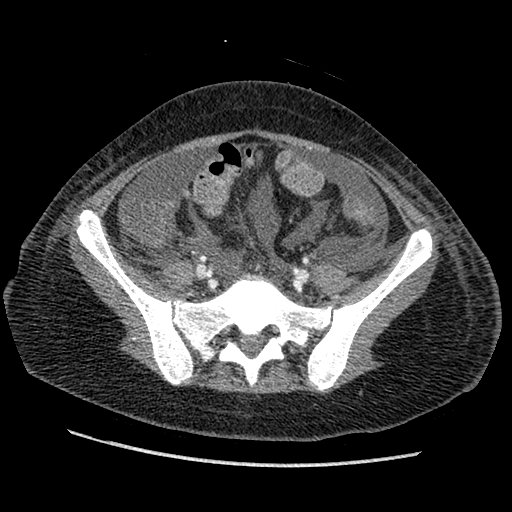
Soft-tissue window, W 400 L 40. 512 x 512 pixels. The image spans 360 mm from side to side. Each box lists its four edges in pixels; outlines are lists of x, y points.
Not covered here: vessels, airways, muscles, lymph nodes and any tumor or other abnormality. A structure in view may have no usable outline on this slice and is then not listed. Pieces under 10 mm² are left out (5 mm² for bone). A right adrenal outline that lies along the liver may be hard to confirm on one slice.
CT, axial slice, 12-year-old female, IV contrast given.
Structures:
- Large intestine: left=117, top=202, right=172, bottom=248; outline (225, 142) (254, 144) (259, 150) (259, 157) (253, 165) (246, 168) (233, 180) (226, 206) (218, 214) (215, 214) (205, 211) (196, 204) (191, 194) (191, 184) (195, 174) (209, 154) (216, 146); left=274, top=151, right=323, bottom=196; left=344, top=198, right=374, bottom=231; about 35.5 cm² on this slice
- Skeleton: outline (84, 210) (89, 210) (99, 219) (109, 249) (128, 278) (148, 295) (163, 302) (170, 301) (172, 319) (176, 315) (174, 302) (200, 304) (212, 300) (241, 279) (268, 282) (287, 299) (305, 308) (325, 310) (330, 306) (329, 322) (319, 328) (304, 326) (302, 329) (307, 335) (303, 344) (284, 340) (273, 323) (257, 332) (246, 333) (233, 322) (204, 343) (212, 354) (206, 358) (173, 321) (173, 328) (189, 353) (191, 374) (176, 384) (172, 383) (154, 357) (150, 332) (141, 312) (119, 282) (80, 240) (77, 229) (81, 225) (79, 216); outline (272, 338) (279, 338) (282, 342) (279, 344) (279, 346) (283, 357) (271, 358) (264, 361) (258, 368) (255, 379) (256, 380) (252, 384) (250, 384) (247, 378) (245, 368) (240, 363) (230, 360) (224, 361) (221, 360) (219, 357) (222, 350) (225, 349) (230, 343) (235, 346) (247, 358) (252, 360) (260, 353); outline (423, 229) (428, 232) (432, 241) (429, 257) (396, 285) (362, 320) (350, 344) (345, 366) (332, 385) (319, 389) (309, 377) (312, 370) (308, 372) (308, 362) (312, 351) (329, 331) (334, 310) (354, 304) (371, 293) (396, 266) (411, 236)
- Outer skin contour: outline (236, 80) (284, 82) (330, 98) (381, 133) (443, 195) (485, 255) (499, 291) (499, 333) (485, 368) (472, 388) (430, 413) (376, 433) (356, 433) (318, 441) (255, 441) (195, 435) (142, 423) (67, 394) (41, 381) (28, 370) (14, 339) (2, 294) (16, 270) (24, 240) (52, 199) (88, 159) (161, 104) (195, 88)